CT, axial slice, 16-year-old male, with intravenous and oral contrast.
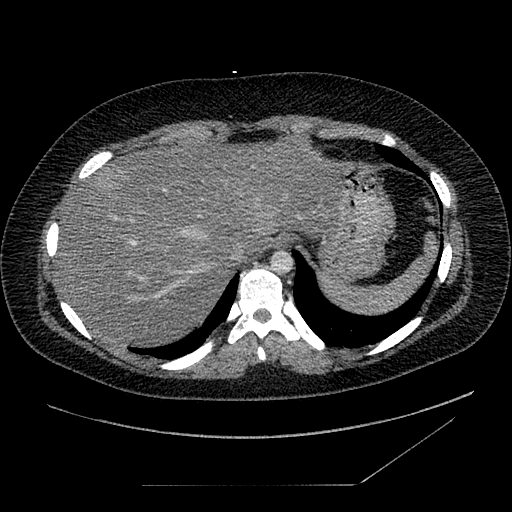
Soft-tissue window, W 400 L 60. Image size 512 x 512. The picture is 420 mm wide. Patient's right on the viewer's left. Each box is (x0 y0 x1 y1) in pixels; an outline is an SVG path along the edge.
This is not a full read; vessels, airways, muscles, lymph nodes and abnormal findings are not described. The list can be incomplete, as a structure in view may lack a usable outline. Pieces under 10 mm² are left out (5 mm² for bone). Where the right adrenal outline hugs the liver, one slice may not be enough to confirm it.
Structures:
Liver at outline M296 134L306 136L318 154L334 161L337 166L335 193L319 236L288 231L245 249L205 318L178 339L132 347L106 341L87 330L62 291L55 262L64 209L88 176L120 156L167 142L261 143Z. Right lung at outline M233 279L237 280V287L227 316L209 333L199 346L183 355L171 359L156 357L144 351L149 348H157L172 344L199 329L204 324L230 281Z. The vertebral canal is at (255 309 270 321). Esophagus at (273 238 283 246). The left lung is at outline M294 252L299 253L313 271L320 294L336 308L357 316H383L392 312L405 304L428 279H431V282L415 314L387 336L373 343L358 346L332 345L314 332L296 305Z; outline M378 145L386 146L388 148L397 150L413 163L420 170V172L417 173L411 171L404 167L395 165L387 160L378 152L376 148Z. Spleen: outline M425 212L430 215L436 232V251L426 276L408 298L383 313L361 315L339 307L321 292L317 280L319 271L349 284L379 286L395 279L412 263L418 252L428 225Z. Stomach at outline M361 170H369L377 176L393 204L396 216L384 245L385 261L382 266L365 279L351 281L337 277L322 267L319 248L336 217L345 181Z. The bone is at (46 224 58 255); outline M63 303L67 304L73 310L79 318L88 336L84 335L79 331L67 318L62 309Z; outline M102 152H108L110 154V157L91 173L85 177H81L80 173L84 165L94 156Z; outline M205 344H209V351L195 363L181 369H167L164 367L165 364L182 358L194 352Z; outline M260 269L272 273L279 279L283 301L292 303L307 326L323 343L320 349L312 346L302 337L287 339L280 331L274 329L262 337L249 330L232 343L228 340L240 317L238 315L230 319L229 314L233 305L240 300L241 276L252 270Z with a hole M264 307L270 312L271 317L262 324L252 316L258 308Z; (258 348 265 359); outline M416 318L419 319V323L405 337L386 349L376 353H372V351L385 339Z; (384 136 393 144); outline M433 172L442 179L447 187L450 196L448 205H446L441 200L432 182L430 176Z; (438 246 451 280). Body surface (skin) at outline M276 72L339 74L395 90L438 115L476 152L499 191L511 240L510 282L496 317L483 335L453 357L390 381L327 397L269 403L165 401L130 395L62 369L30 347L17 330L2 294L0 241L20 190L56 139L96 106L145 86L186 78H229Z.